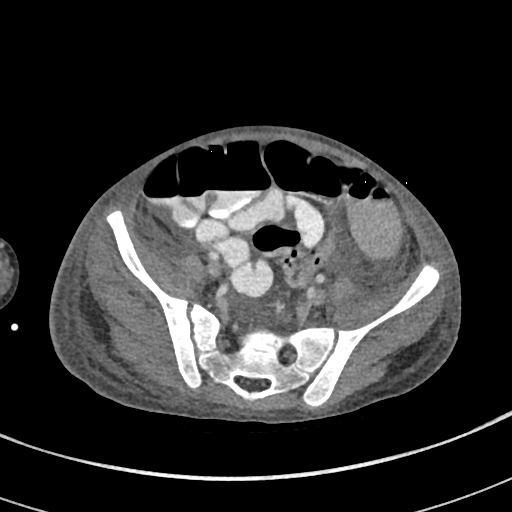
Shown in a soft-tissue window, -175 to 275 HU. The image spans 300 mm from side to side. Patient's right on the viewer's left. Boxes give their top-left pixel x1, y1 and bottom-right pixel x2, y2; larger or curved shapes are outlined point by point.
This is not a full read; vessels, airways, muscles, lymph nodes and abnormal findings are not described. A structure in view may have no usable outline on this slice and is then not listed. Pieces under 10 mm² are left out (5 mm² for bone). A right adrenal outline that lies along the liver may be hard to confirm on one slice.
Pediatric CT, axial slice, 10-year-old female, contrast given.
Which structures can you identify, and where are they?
| Organ or tissue | Where |
|---|---|
| Small intestine | outline [272, 186, 314, 205, 323, 215, 325, 230, 318, 243, 307, 248, 302, 244, 302, 234, 294, 226, 273, 222, 258, 225, 250, 233, 248, 242, 256, 253, 268, 260, 274, 278, 264, 295, 248, 297, 232, 287, 229, 280, 231, 268, 222, 256, 198, 244, 195, 227, 206, 213, 210, 191, 265, 191]; 25.5 cm² |
| Large intestine | outline [237, 139, 258, 142, 262, 162, 266, 144, 284, 139, 365, 170, 388, 189, 399, 208, 404, 238, 398, 252, 383, 260, 367, 256, 352, 237, 347, 208, 341, 202, 325, 205, 282, 191, 273, 183, 264, 190, 210, 189, 203, 216, 190, 228, 169, 220, 143, 197, 141, 188, 145, 179, 171, 154, 199, 144]; outline [265, 224, 295, 228, 301, 236, 301, 245, 308, 250, 313, 249, 336, 226, 339, 233, 339, 244, 309, 284, 292, 290, 288, 287, 277, 260, 262, 255, 250, 245, 250, 236, 253, 231]; 62.5 cm² |
| Bones | outline [116, 211, 121, 213, 135, 253, 146, 273, 163, 292, 187, 302, 186, 317, 189, 322, 189, 335, 200, 380, 196, 387, 191, 387, 179, 370, 168, 323, 158, 298, 130, 270, 121, 256, 114, 231, 107, 220, 107, 217]; outline [195, 304, 217, 319, 219, 327, 214, 340, 223, 354, 238, 352, 244, 347, 248, 336, 259, 332, 287, 337, 309, 328, 331, 328, 333, 342, 321, 363, 309, 371, 307, 379, 294, 389, 284, 395, 273, 393, 261, 398, 245, 398, 227, 384, 213, 381, 200, 364, 190, 313] with a hole [285, 342, 290, 343, 297, 353, 296, 360, 289, 366, 283, 366, 277, 358, 277, 351] with a hole [235, 375, 267, 378, 271, 385, 261, 392, 247, 392, 233, 381]; outline [425, 266, 430, 266, 438, 273, 438, 279, 431, 290, 408, 308, 388, 317, 368, 330, 351, 351, 328, 398, 318, 405, 307, 403, 304, 394, 333, 353, 339, 331, 361, 328, 391, 310, 406, 294] |
| Skin surface | x1=1 y1=240 x2=18 y2=306; outline [249, 125, 296, 128, 345, 144, 400, 182, 441, 228, 459, 271, 459, 330, 448, 357, 417, 387, 357, 411, 316, 421, 267, 424, 195, 419, 144, 411, 113, 401, 72, 374, 58, 357, 49, 329, 52, 289, 69, 243, 93, 204, 117, 181, 142, 165, 210, 132] |